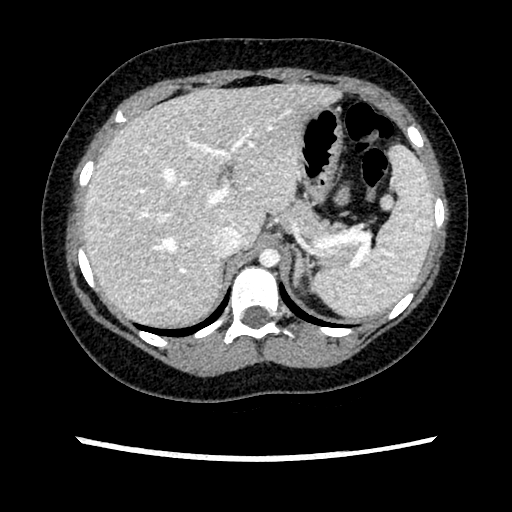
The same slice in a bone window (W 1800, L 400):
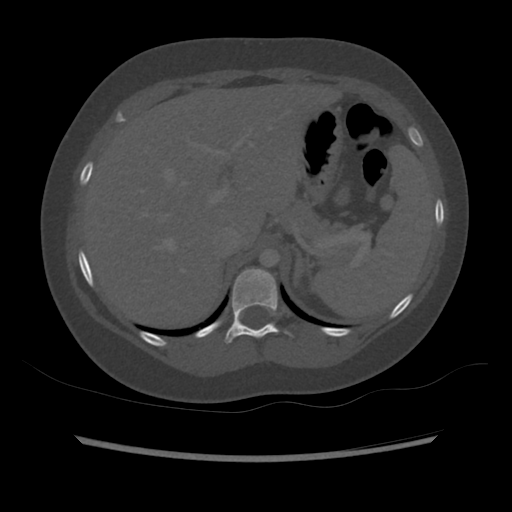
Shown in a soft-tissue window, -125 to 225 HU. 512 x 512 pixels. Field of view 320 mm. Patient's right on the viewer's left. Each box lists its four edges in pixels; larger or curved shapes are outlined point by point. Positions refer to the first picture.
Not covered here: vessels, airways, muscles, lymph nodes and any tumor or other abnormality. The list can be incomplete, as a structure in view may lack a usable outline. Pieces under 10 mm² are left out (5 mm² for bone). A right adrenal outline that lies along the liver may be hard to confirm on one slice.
Axial CT image, 10 y, female, contrast-enhanced.
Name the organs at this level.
Spinal canal, right lung, left lung, liver, spleen, stomach, pancreas, small intestine, large intestine and left adrenal gland.
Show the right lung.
Outline (220, 308) (217, 316) (210, 323) (201, 326) (186, 335) (166, 335) (152, 331) (153, 329) (161, 331) (181, 330) (183, 328) (194, 327) (208, 319); about 1.5 cm² on this slice.
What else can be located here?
- Spinal canal: outline (251, 306) (263, 306) (269, 311) (271, 315) (269, 320) (259, 328) (250, 327) (243, 323) (241, 320) (242, 312) (246, 308)
- Left lung: outline (282, 292) (284, 292) (300, 310) (302, 310) (308, 316) (317, 319) (319, 322) (318, 323) (307, 321) (298, 316) (286, 304) (286, 302) (283, 299); about 1.1 cm² on this slice
- Liver: outline (300, 82) (329, 86) (342, 95) (312, 112) (305, 120) (299, 137) (295, 191) (286, 205) (266, 215) (255, 242) (225, 261) (219, 293) (210, 310) (198, 321) (174, 328) (147, 325) (120, 313) (106, 298) (92, 273) (82, 232) (84, 198) (92, 173) (113, 136) (141, 112) (188, 92); about 154.0 cm² on this slice
- Spleen: outline (393, 144) (408, 148) (421, 163) (429, 180) (433, 195) (429, 247) (413, 285) (401, 298) (372, 315) (345, 316) (332, 309) (314, 291) (312, 278) (327, 268) (355, 268) (376, 245) (378, 233) (399, 197) (394, 186) (394, 169) (387, 153); about 36.5 cm² on this slice
- Stomach: outline (326, 107) (332, 107) (338, 113) (343, 127) (343, 141) (329, 192) (324, 203) (317, 207) (309, 201) (301, 185) (298, 174) (299, 153) (302, 130) (307, 119) (313, 113); about 13.1 cm² on this slice
- Pancreas: outline (297, 199) (305, 202) (322, 218) (327, 219) (332, 223) (342, 222) (347, 227) (335, 233) (322, 236) (310, 244) (304, 240) (295, 226) (293, 225) (291, 227) (291, 232) (288, 233) (280, 223) (279, 216); outline (351, 242) (359, 242) (359, 247) (351, 260) (346, 265) (322, 268) (318, 265) (316, 257) (323, 256) (325, 250) (328, 248); about 8.8 cm² on this slice
- Small intestine: outline (345, 180) (353, 181) (350, 191) (350, 197) (346, 204) (338, 205) (334, 202) (333, 195) (338, 186); about 1.5 cm² on this slice
- Large intestine: outline (358, 99) (364, 100) (390, 118) (396, 129) (395, 136) (382, 144) (382, 149) (389, 162) (389, 169) (373, 204) (364, 200) (366, 187) (360, 178) (360, 161) (353, 151) (344, 127) (344, 112) (348, 105); about 12.5 cm² on this slice
- Left adrenal gland: outline (298, 260) (302, 261) (305, 264) (301, 286) (295, 286) (292, 281) (294, 265); about 1.1 cm² on this slice
- Skeleton: outline (80, 250) (85, 254) (91, 270) (93, 278) (92, 286) (88, 283) (80, 268) (78, 261) (78, 254); left=80, top=162, right=93, bottom=185; left=116, top=112, right=125, bottom=121; left=139, top=332, right=166, bottom=346; left=195, top=320, right=221, bottom=338; outline (251, 268) (262, 269) (273, 277) (277, 292) (277, 307) (273, 312) (271, 309) (259, 304) (250, 305) (242, 310) (239, 320) (242, 324) (252, 329) (259, 329) (267, 323) (273, 323) (278, 331) (269, 332) (261, 337) (245, 334) (238, 335) (227, 343) (224, 340) (226, 332) (234, 320) (232, 308) (234, 283) (236, 278) (244, 270); left=321, top=327, right=350, bottom=336; left=389, top=293, right=412, bottom=318; left=408, top=127, right=422, bottom=146; left=434, top=199, right=444, bottom=225
- Outer skin contour: outline (205, 38) (323, 38) (367, 48) (391, 61) (409, 77) (439, 115) (457, 147) (467, 190) (467, 235) (453, 287) (433, 324) (417, 343) (396, 362) (362, 381) (321, 393) (275, 393) (218, 403) (188, 403) (153, 397) (125, 385) (106, 372) (75, 338) (54, 300) (44, 268) (40, 223) (46, 182) (66, 132) (92, 93) (122, 64) (152, 48)